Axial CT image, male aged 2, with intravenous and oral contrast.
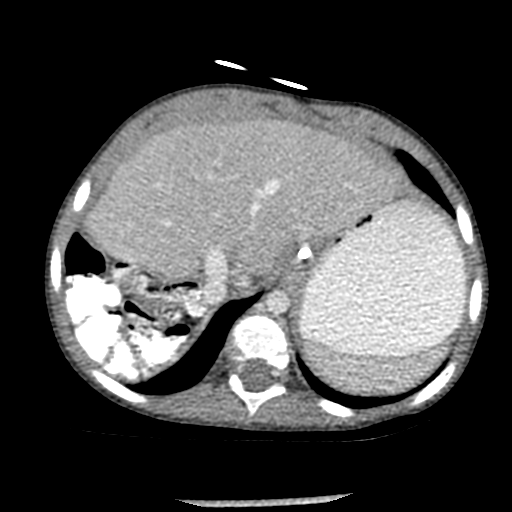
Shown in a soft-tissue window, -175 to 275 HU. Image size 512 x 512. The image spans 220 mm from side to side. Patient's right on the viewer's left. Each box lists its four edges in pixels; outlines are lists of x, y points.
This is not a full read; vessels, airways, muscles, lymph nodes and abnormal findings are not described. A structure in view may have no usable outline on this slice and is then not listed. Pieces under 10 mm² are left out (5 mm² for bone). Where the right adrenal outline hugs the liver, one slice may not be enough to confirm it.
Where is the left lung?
Outline (304, 367) (321, 383) (335, 392) (338, 392) (346, 396) (359, 398) (392, 399) (368, 407) (352, 407) (349, 405) (344, 405) (337, 401) (329, 399) (319, 393) (306, 378) (303, 371); outline (400, 151) (408, 154) (429, 174) (445, 197) (447, 207) (438, 202) (430, 194) (414, 182) (398, 156) (398, 153).
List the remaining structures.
Large intestine: outline (76, 224) (82, 225) (102, 248) (137, 268) (180, 280) (199, 279) (203, 284) (210, 304) (207, 311) (173, 358) (149, 375) (135, 380) (113, 377) (97, 367) (76, 340) (62, 293) (64, 241)
Liver: outline (247, 117) (292, 120) (330, 132) (386, 166) (397, 179) (399, 192) (368, 209) (325, 240) (306, 240) (295, 244) (266, 274) (240, 270) (224, 253) (209, 248) (201, 255) (202, 269) (198, 275) (190, 278) (165, 275) (144, 269) (113, 253) (88, 231) (83, 219) (100, 199) (112, 172) (148, 136) (174, 126)
Right lung: outline (252, 297) (256, 297) (255, 300) (234, 319) (213, 362) (198, 381) (184, 389) (169, 393) (145, 393) (137, 389) (137, 386) (145, 384) (175, 366) (192, 349) (223, 306) (229, 302)
Spinal canal: left=239, top=358, right=276, bottom=391
Esophagus: left=294, top=244, right=317, bottom=266
Stomach: outline (399, 197) (416, 198) (440, 210) (450, 220) (463, 244) (470, 269) (470, 289) (465, 312) (455, 333) (437, 347) (393, 358) (347, 355) (302, 338) (298, 332) (297, 300) (308, 271) (322, 248) (372, 208)
Spleen: outline (303, 341) (343, 356) (372, 360) (410, 358) (450, 342) (452, 344) (439, 365) (413, 388) (390, 395) (366, 396) (347, 393) (321, 381) (302, 357)
Bones: left=50, top=247, right=60, bottom=290; left=73, top=180, right=89, bottom=211; outline (94, 370) (106, 375) (131, 392) (139, 396) (142, 396) (145, 399) (145, 401) (133, 402) (109, 390) (98, 381) (92, 373) (92, 371); outline (234, 374) (237, 376) (241, 382) (243, 390) (246, 392) (263, 392) (274, 385) (282, 386) (285, 389) (285, 391) (279, 395) (273, 396) (263, 401) (255, 411) (252, 414) (250, 414) (246, 402) (231, 388) (229, 380) (230, 377); left=233, top=315, right=288, bottom=369; left=319, top=400, right=352, bottom=417; outline (450, 364) (454, 365) (454, 369) (445, 384) (427, 399) (414, 404) (413, 402) (416, 396); left=457, top=206, right=472, bottom=243; left=469, top=279, right=481, bottom=321
Skin surface: outline (222, 82) (280, 88) (317, 98) (360, 102) (376, 107) (416, 132) (456, 178) (473, 212) (483, 245) (488, 274) (487, 308) (478, 339) (463, 371) (450, 389) (429, 407) (341, 432) (267, 433) (181, 424) (146, 415) (109, 399) (86, 382) (65, 357) (54, 334) (45, 297) (48, 247) (64, 198) (101, 145) (138, 109) (177, 90)